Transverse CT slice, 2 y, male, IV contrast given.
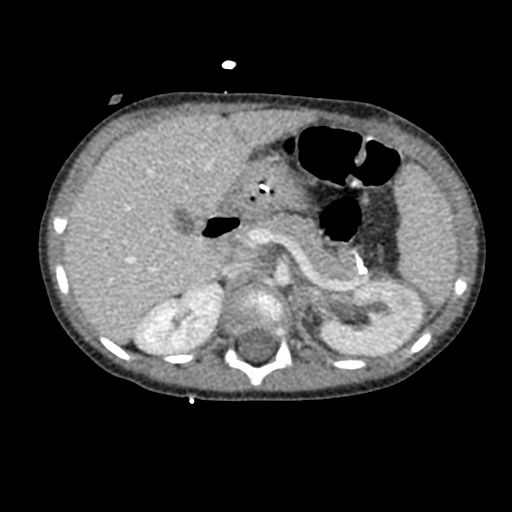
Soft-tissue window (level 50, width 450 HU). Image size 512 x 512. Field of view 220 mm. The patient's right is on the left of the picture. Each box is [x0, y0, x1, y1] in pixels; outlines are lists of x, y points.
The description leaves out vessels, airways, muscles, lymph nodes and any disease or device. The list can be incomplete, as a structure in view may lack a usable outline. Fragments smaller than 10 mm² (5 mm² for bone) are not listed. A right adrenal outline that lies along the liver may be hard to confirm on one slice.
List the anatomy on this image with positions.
[{"structure": "liver", "location": ["outline 262,109 297,110 313,114 316,119 270,143 256,143 233,183 201,218 198,219 185,203 175,204 168,215 169,224 178,236 185,239 195,236 221,256 241,250 248,257 227,263 212,279 194,281 177,294 158,299 142,313 125,344 120,345 98,332 86,320 76,302 66,275 63,246 73,202 101,156 125,135 161,120 181,115 233,114"]},
{"structure": "right kidney", "location": ["outline 202,282 216,282 223,291 219,317 203,343 194,349 176,354 149,353 139,348 134,340 134,332 142,317 163,299 179,298 188,286"]},
{"structure": "gallbladder", "location": ["[170, 205, 197, 237]"]},
{"structure": "duodenum", "location": ["[200, 212, 244, 253]"]},
{"structure": "stomach", "location": ["outline 263,158 278,161 294,176 309,199 311,209 306,211 276,210 261,217 251,217 224,211 221,208 223,199 247,168"]},
{"structure": "pancreas", "location": ["outline 277,212 290,212 302,218 310,227 319,244 333,258 358,273 348,280 325,277 315,269 300,243 285,231 259,226 249,228 245,234 251,241 260,245 256,249 243,247 233,240 233,235 249,222 265,218"]},
{"structure": "vertebral canal", "location": ["[238, 328, 274, 361]"]},
{"structure": "large bowel", "location": ["outline 317,123 362,130 390,144 404,157 403,164 386,185 367,193 362,231 347,246 327,244 320,235 314,216 322,201 343,189 308,179 281,152 281,141 285,136"]},
{"structure": "left kidney", "location": ["outline 371,281 395,281 416,290 424,305 423,320 405,343 386,355 339,353 320,336 320,325 324,319 332,318 347,326 369,326 371,322 368,313 385,311 388,306 380,301 357,306 350,297 356,288"]},
{"structure": "spleen", "location": ["outline 407,162 418,164 433,179 454,218 457,272 449,296 438,310 433,310 424,295 397,273 400,213 393,185"]},
{"structure": "bone", "location": ["[54, 218, 66, 233]", "[56, 266, 68, 293]", "[100, 337, 129, 359]", "[165, 354, 192, 363]", "outline 283,341 289,352 290,363 286,364 284,367 276,368 267,373 256,385 251,382 250,378 245,372 239,368 232,367 226,360 226,354 229,350 232,350 240,361 248,364 253,368 260,368 275,361 276,355", "[249, 292, 280, 319]", "[334, 360, 364, 369]", "[410, 333, 430, 352]", "[455, 279, 466, 294]"]},
{"structure": "body surface (skin)", "location": ["outline 181,91 259,92 364,102 405,118 437,140 454,160 475,198 485,239 485,264 477,299 464,325 449,344 420,369 390,386 346,397 301,401 210,401 171,396 122,379 89,358 54,314 40,270 39,229 50,188 71,152 104,119 142,99"]}]